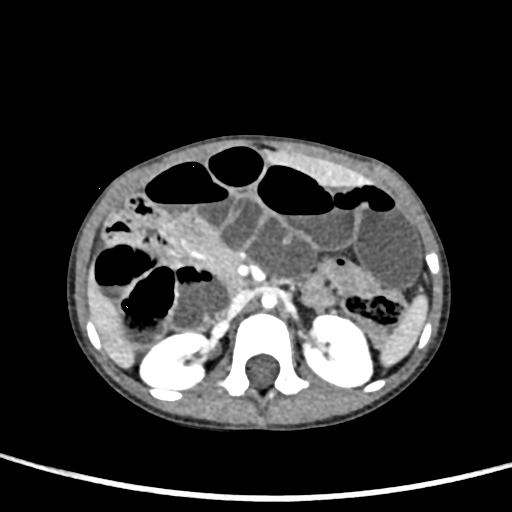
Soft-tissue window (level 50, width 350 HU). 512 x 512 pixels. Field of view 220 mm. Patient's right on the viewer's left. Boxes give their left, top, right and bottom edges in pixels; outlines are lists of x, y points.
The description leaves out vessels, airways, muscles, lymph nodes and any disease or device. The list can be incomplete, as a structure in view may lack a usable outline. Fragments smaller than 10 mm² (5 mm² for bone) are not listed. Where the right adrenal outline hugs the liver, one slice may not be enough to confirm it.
Axial CT image, 5 y, female, with contrast.
Anatomy:
[{"structure": "vertebral canal", "location": ["left=246, top=353, right=279, bottom=387"]},
{"structure": "liver", "location": ["outline (89, 269) (97, 292) (109, 304) (113, 311) (125, 343) (133, 356) (134, 363) (131, 367) (122, 367) (112, 359) (94, 325) (87, 300)", "outline (263, 148) (284, 150) (334, 162) (356, 171) (366, 177) (370, 182) (331, 185) (303, 168) (271, 160) (264, 153)"]},
{"structure": "spleen", "location": ["outline (419, 294) (424, 294) (428, 302) (427, 314) (419, 335) (411, 349) (403, 357) (392, 365) (384, 367) (380, 361) (380, 354) (404, 318) (414, 298)"]},
{"structure": "duodenum", "location": ["outline (180, 265) (196, 265) (211, 270) (235, 293) (223, 316) (204, 331) (172, 331) (170, 329) (170, 320) (178, 291) (175, 269)"]},
{"structure": "small bowel", "location": ["outline (235, 144) (256, 146) (271, 162) (301, 169) (328, 186) (370, 183) (384, 188) (407, 213) (419, 235) (423, 256) (419, 277) (405, 289) (390, 287) (360, 266) (351, 244) (344, 249) (322, 251) (315, 266) (294, 279) (271, 278) (258, 264) (242, 263) (233, 280) (226, 281) (206, 265) (179, 263) (173, 268) (176, 294) (167, 329) (136, 358) (116, 312) (93, 278) (92, 252) (102, 222) (117, 203) (164, 168)"]},
{"structure": "large bowel", "location": ["outline (334, 255) (346, 257) (377, 283) (402, 293) (407, 301) (406, 310) (379, 351) (366, 330) (342, 310) (338, 289) (322, 271) (321, 274) (335, 299) (334, 305) (316, 313) (299, 300) (300, 291) (311, 274) (318, 268) (321, 271) (323, 260)"]},
{"structure": "right kidney", "location": ["outline (186, 332) (194, 332) (205, 338) (205, 345) (193, 355) (204, 369) (204, 378) (191, 387) (179, 390) (157, 388) (146, 383) (139, 370) (140, 364) (148, 351) (163, 339)"]},
{"structure": "left kidney", "location": ["outline (319, 315) (335, 315) (349, 320) (364, 335) (373, 372) (364, 384) (351, 387) (335, 385) (320, 377) (308, 366) (303, 352) (304, 342) (316, 347) (328, 361) (330, 360) (330, 343) (319, 341) (312, 325) (313, 320)"]},
{"structure": "bone", "location": ["left=87, top=322, right=100, bottom=348", "left=150, top=388, right=181, bottom=400", "outline (262, 313) (273, 316) (284, 323) (289, 336) (294, 373) (308, 384) (295, 393) (285, 394) (280, 391) (275, 386) (280, 372) (279, 362) (271, 354) (261, 352) (249, 357) (245, 363) (244, 371) (248, 386) (240, 395) (232, 395) (221, 383) (231, 370) (238, 328) (247, 318)", "left=365, top=380, right=384, bottom=391", "left=419, top=324, right=430, bottom=347", "left=426, top=253, right=438, bottom=273"]},
{"structure": "body surface (skin)", "location": ["outline (260, 136) (303, 139) (362, 154) (387, 165) (406, 181) (427, 210) (447, 259) (450, 307) (446, 328) (429, 363) (405, 389) (376, 409) (349, 421) (292, 434) (232, 433) (175, 425) (148, 413) (119, 394) (98, 373) (80, 347) (67, 304) (67, 273) (74, 240) (99, 195) (127, 170) (199, 142)"]}]